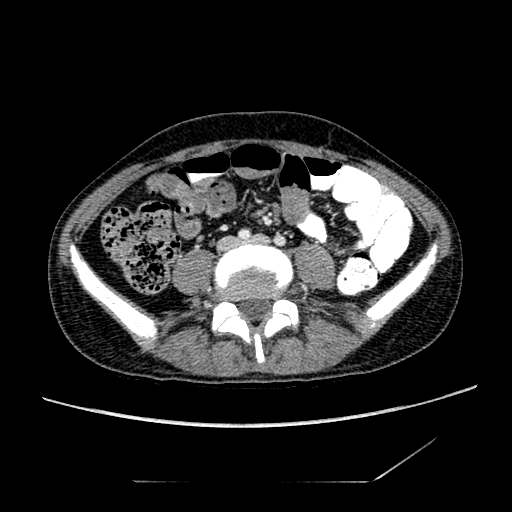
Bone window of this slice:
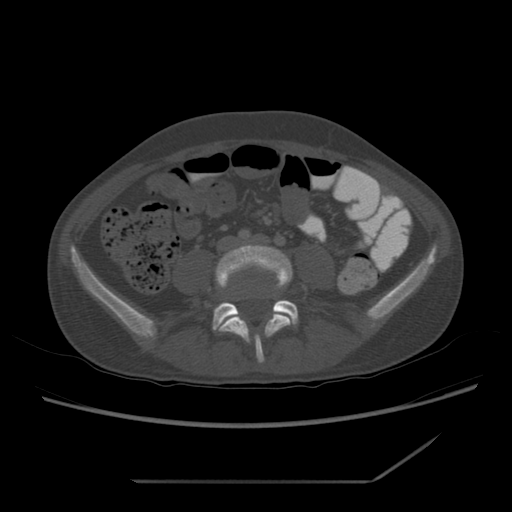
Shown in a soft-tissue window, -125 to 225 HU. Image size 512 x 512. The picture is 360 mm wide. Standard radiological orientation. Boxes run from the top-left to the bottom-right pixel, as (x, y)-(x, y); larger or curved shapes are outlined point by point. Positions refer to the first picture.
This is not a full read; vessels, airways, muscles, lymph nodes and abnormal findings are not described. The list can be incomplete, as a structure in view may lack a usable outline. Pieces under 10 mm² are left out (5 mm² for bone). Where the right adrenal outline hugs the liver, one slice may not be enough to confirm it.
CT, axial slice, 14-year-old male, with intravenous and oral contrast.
On this slice:
- Large bowel: outline (159, 171) (157, 194) (171, 207) (172, 227) (179, 237) (181, 252) (170, 263) (167, 288) (156, 294) (143, 294) (126, 282) (122, 268) (104, 253) (99, 223) (102, 214) (111, 207) (122, 206) (133, 213) (138, 205) (149, 200) (152, 196) (145, 182); (336, 251)-(381, 296); area 36.6 cm²
- Small bowel: outline (247, 143) (261, 143) (285, 152) (336, 160) (373, 176) (402, 199) (409, 209) (409, 245) (382, 273) (368, 253) (353, 247) (361, 234) (356, 224) (346, 217) (346, 204) (334, 199) (330, 190) (312, 189) (309, 193) (309, 209) (325, 223) (324, 244) (283, 220) (275, 174) (246, 180) (235, 170) (218, 177) (233, 185) (237, 208) (218, 217) (197, 213) (201, 231) (191, 239) (184, 238) (174, 222) (174, 208) (178, 202) (159, 191) (161, 174) (185, 160); area 72.0 cm²
- Bone: outline (71, 246) (75, 248) (80, 260) (106, 288) (138, 312) (152, 320) (153, 327) (155, 329) (152, 336) (146, 337) (132, 331) (113, 311) (85, 287) (79, 276) (77, 268) (72, 261) (70, 251); outline (225, 301) (233, 304) (236, 307) (239, 317) (246, 323) (249, 330) (249, 341) (246, 341) (241, 336) (233, 332) (219, 331) (217, 329) (214, 330) (212, 328) (214, 309); outline (240, 246) (247, 248) (268, 246) (279, 250) (290, 263) (292, 272) (290, 280) (281, 287) (278, 287) (276, 285) (278, 280) (274, 272) (252, 265) (232, 273) (229, 276) (226, 285) (221, 287) (216, 280) (216, 267) (220, 259) (226, 253); (254, 334)-(263, 362); (264, 299)-(297, 336); outline (434, 245) (436, 247) (436, 251) (434, 254) (435, 258) (433, 262) (429, 265) (426, 274) (419, 284) (389, 312) (380, 318) (372, 319) (367, 314) (368, 310) (410, 274) (428, 256)
- Body surface (skin): outline (270, 110) (309, 114) (342, 126) (406, 169) (442, 201) (457, 228) (463, 258) (459, 297) (444, 330) (424, 350) (399, 363) (361, 375) (318, 381) (204, 385) (141, 379) (110, 371) (90, 361) (62, 331) (48, 287) (50, 241) (66, 207) (115, 162) (174, 124) (210, 114)